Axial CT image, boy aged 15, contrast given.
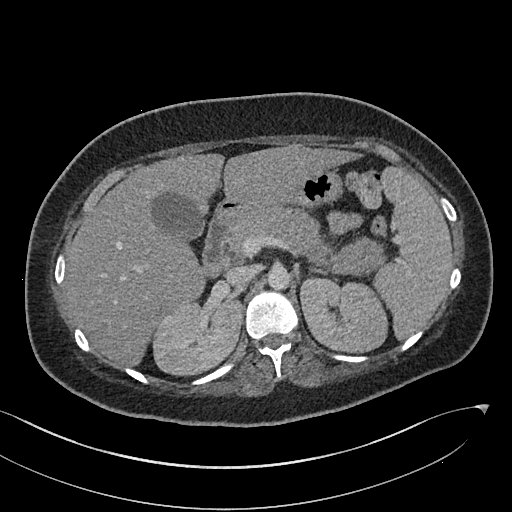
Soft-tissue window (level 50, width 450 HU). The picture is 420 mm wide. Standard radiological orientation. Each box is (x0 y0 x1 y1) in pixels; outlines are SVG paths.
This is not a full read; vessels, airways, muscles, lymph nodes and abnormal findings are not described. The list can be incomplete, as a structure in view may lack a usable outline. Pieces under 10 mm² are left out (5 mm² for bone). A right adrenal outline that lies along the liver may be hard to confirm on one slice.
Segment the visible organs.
[{"structure": "liver", "location": ["outline M282 146L321 147L363 155L308 175L285 193L278 204L257 207L253 201L229 196L219 187L210 197L209 210L205 214L184 191L167 188L156 192L149 201L151 220L158 229L188 246L204 279L203 291L197 299L182 303L160 319L137 364L122 365L100 353L72 320L63 287L70 246L97 204L128 176L160 160L198 153L220 154L227 159Z"]},
{"structure": "gallbladder", "location": ["outline M166 190H175L185 194L200 210L204 223L203 229L197 237L189 240L183 239L161 229L154 222L150 210L151 200L158 193Z"]},
{"structure": "right kidney", "location": ["outline M229 299H238L241 302L242 319L237 341L221 362L191 375H173L157 366L152 347L154 334L159 323L169 313L184 304H197L200 307V324L207 329L217 307Z"]},
{"structure": "duodenum", "location": ["outline M214 216L219 221L230 224L231 229L227 234L223 244L221 271L217 277L207 278L205 277L203 272L202 253L210 222Z"]},
{"structure": "stomach", "location": ["outline M225 197L243 201H250L254 204L255 207L253 209L241 213L232 222L220 220L216 217L215 211L219 203Z", "outline M329 169H334L342 180V191L335 200L320 207H309L285 203L283 201V197L287 193L294 190L305 178Z"]},
{"structure": "pancreas", "location": ["outline M270 206L297 208L318 221L320 229L317 236L326 248L325 260L321 265L318 266L301 255H295L282 240L269 235L247 237L242 243L243 257H239L228 248L226 239L238 217L252 210Z", "outline M362 236H366L371 240L381 243L386 256V261L377 270L363 275L333 273L330 270V267L332 256L335 252Z"]},
{"structure": "spinal canal", "location": ["outline M274 332L284 336V341L278 347L271 348L261 342V340L266 335Z"]},
{"structure": "left kidney", "location": ["outline M314 277L328 278L340 286L347 282H360L374 291L387 319V336L378 348L359 353L345 352L327 347L314 337L300 302L302 284Z"]},
{"structure": "small intestine", "location": ["outline M330 209L360 213L364 216V221L359 227L345 232L338 239L336 249L331 255L329 271H326L321 268L326 261L328 253V249L322 241V237L328 228V221L326 219L325 213Z"]},
{"structure": "large intestine", "location": ["outline M369 168L377 170L381 173V202L375 208L367 207L361 203L354 194L346 187L344 182L345 175L349 170L364 172Z", "outline M378 213L382 215L386 222L387 234L384 238L376 236L370 231V223Z"]},
{"structure": "spleen", "location": ["outline M387 166L404 171L428 192L445 220L452 247V269L440 304L422 328L403 340L396 337L392 314L372 283L400 246L392 218V203L382 186V175Z"]},
{"structure": "bones", "location": ["outline M60 257L63 260L64 274L61 281L58 282L56 279L55 271L58 259Z", "outline M76 330H79L86 339L88 344L87 350L81 348L78 345L75 339Z", "(126 369 146 382)", "outline M227 365H229L230 368L223 374L203 383H194L195 381Z", "outline M270 292L283 296L290 303L295 312L297 322L287 333L274 330L268 331L259 338L252 337L246 328V313L248 305L255 296L261 293Z", "outline M283 344H290V347L281 354L279 368L280 374L278 376L271 356L266 353L263 354L260 350L265 347L272 350H276Z", "(335 356 364 361)", "(402 332 421 349)", "outline M443 199L446 200L453 208L455 212V219L451 220L447 216L443 207Z", "(450 269 460 287)"]},
{"structure": "skin surface", "location": ["outline M280 92L334 94L377 106L427 136L456 165L481 207L493 256L491 304L483 331L473 348L449 367L352 407L256 427L184 425L132 417L100 407L63 387L44 370L34 354L24 304L30 234L38 210L58 177L91 140L133 116L194 100Z"]}]